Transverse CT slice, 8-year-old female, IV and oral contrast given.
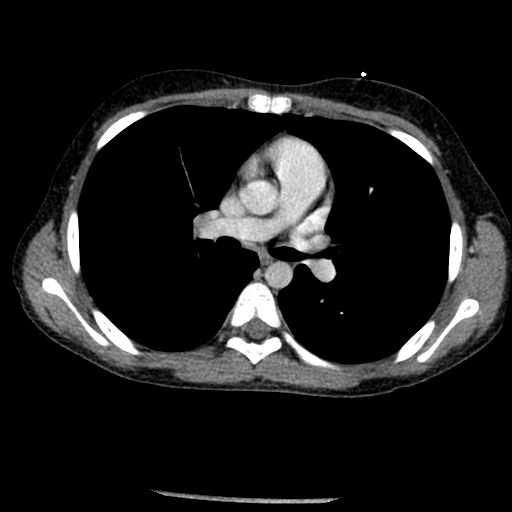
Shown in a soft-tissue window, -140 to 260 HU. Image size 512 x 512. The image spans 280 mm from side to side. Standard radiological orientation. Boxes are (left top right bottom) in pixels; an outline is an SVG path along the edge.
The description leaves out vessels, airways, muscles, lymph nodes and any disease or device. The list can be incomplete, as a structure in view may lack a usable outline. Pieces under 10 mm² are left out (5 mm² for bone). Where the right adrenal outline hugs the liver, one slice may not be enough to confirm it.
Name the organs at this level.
Right lung, heart, spinal canal, esophagus and left lung.
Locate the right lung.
Outline M176 106L274 114L283 117V128L260 143L239 164L217 205L211 209H203L197 200L182 151L177 147L192 203L200 210L191 219V239L215 243L219 238H232L243 250L255 253L258 265L218 329L208 339L189 349L171 351L145 345L126 334L91 295L80 261L78 207L84 183L99 152L135 122Z.
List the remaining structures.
- Heart: outline M283 134L312 145L329 168L334 187L327 219L316 235L295 245L249 241L236 232L228 219L224 207L226 194L243 162L262 144Z
- Spinal canal: (246 320 267 339)
- Esophagus: (258 250 272 265)
- Left lung: outline M286 114L353 122L379 130L422 158L431 167L441 188L449 216L447 275L443 289L423 324L398 348L377 359L344 363L315 353L293 333L280 308L278 295L290 284L298 266L302 264L319 282L329 284L338 272L334 259L322 253L328 248H335L339 253L344 248L343 242H334L326 230L338 191L330 165L311 141L284 126Z with a hole M369 183L375 187L368 201L367 185Z; (286 248 302 260)
- Skeleton: outline M46 278H52L59 284L66 297L82 319L94 331L105 339L107 342L106 345L97 342L91 336L72 309L62 298L56 294L47 292L42 287V282Z; (67 214 78 270); outline M95 312L102 314L113 324L126 337L131 346L137 352L130 353L117 346L98 325L94 314Z; outline M137 112H141L143 113V115L127 125L104 144L99 147L98 146V142L101 137L114 123L121 118Z; outline M274 337H276L279 340L280 346L255 363H253L244 353L233 347H230L227 344L228 341L232 338H240L248 344L253 343L261 345L266 340Z; (232 283 279 326); (252 94 290 112); outline M286 334L289 335L301 348L322 363L315 364L305 359L286 339Z; outline M393 131L402 132L415 138L427 150L431 157V161L424 158L402 140L393 135Z; outline M429 323L433 324V328L421 346L409 357L398 360L399 354L403 346L419 330Z; outline M466 299H473L478 303L477 311L471 316L465 317L457 322L443 337L430 356L423 361H419L418 357L427 351L437 340L453 319L460 304Z; (449 225 462 278)
- Outer skin contour: outline M173 69L211 70L279 84L338 77L368 78L407 88L431 102L453 127L510 218V299L494 337L471 357L421 383L366 397H319L263 391L182 389L141 383L106 371L46 336L30 320L16 291L12 276L16 246L36 213L64 152L92 112L129 81Z